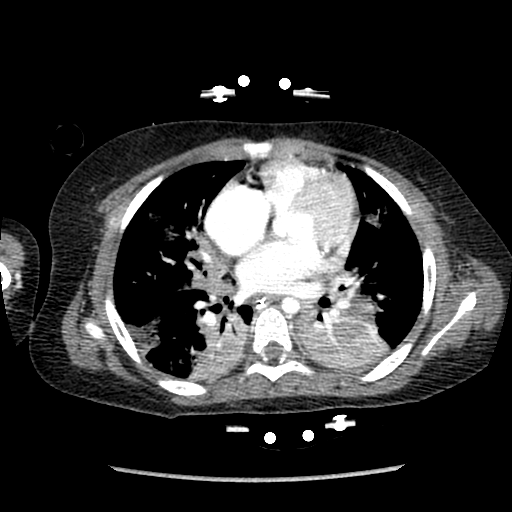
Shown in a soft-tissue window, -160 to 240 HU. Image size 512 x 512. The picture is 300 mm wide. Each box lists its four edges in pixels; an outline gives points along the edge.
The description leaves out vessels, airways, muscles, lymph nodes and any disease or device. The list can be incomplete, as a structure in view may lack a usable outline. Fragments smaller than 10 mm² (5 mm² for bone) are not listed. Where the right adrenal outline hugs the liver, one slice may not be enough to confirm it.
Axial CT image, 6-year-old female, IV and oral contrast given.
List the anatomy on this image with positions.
The right lung is at outline (231, 160) (241, 160) (244, 165) (225, 183) (185, 233) (196, 246) (188, 253) (185, 262) (192, 273) (191, 286) (204, 291) (207, 296) (193, 306) (205, 345) (191, 352) (188, 374) (178, 377) (159, 370) (146, 357) (158, 343) (156, 330) (151, 325) (126, 323) (116, 309) (113, 274) (118, 248) (137, 210) (168, 176) (193, 164); about 48.1 cm² on this slice. Heart: outline (290, 155) (319, 158) (338, 168) (348, 178) (355, 193) (358, 220) (347, 255) (328, 281) (309, 291) (280, 293) (254, 287) (231, 273) (211, 248) (204, 224) (211, 203) (238, 172) (261, 160); about 57.2 cm² on this slice. Esophagus at left=254, top=294, right=274, bottom=309. The spinal canal is at left=264, top=342, right=282, bottom=360. Left lung: outline (346, 165) (363, 171) (389, 195) (408, 221) (421, 250) (421, 308) (409, 332) (393, 347) (378, 332) (376, 303) (362, 291) (358, 274) (346, 267) (360, 220) (354, 188) (341, 168); about 29.3 cm² on this slice. Skeleton: left=1, top=263, right=10, bottom=288; left=86, top=323, right=102, bottom=337; outline (109, 300) (133, 342) (136, 354) (139, 359) (138, 361) (133, 359) (124, 349) (112, 329) (106, 313) (106, 304); outline (157, 178) (160, 178) (159, 183) (147, 195) (131, 216) (127, 224) (124, 227) (122, 227) (122, 218) (132, 200) (145, 186); left=161, top=381, right=204, bottom=395; left=246, top=144, right=269, bottom=152; outline (290, 361) (298, 362) (306, 367) (309, 370) (309, 372) (307, 373) (291, 370) (283, 373) (274, 380) (271, 380) (262, 373) (256, 371) (252, 373) (248, 372) (248, 368) (254, 364) (275, 367); left=253, top=309, right=291, bottom=354; outline (406, 345) (409, 346) (409, 350) (406, 356) (390, 372) (378, 379) (364, 379) (382, 361); outline (367, 168) (378, 173) (393, 184) (403, 196) (411, 211) (407, 212) (404, 210) (388, 192) (368, 174) (366, 171); outline (472, 292) (475, 294) (475, 303) (473, 307) (467, 310) (455, 321) (436, 340) (426, 353) (423, 353) (422, 351) (432, 338) (450, 323) (458, 311) (458, 308) (462, 301); left=423, top=250, right=436, bottom=309. Outer skin contour: outline (185, 120) (359, 122) (398, 132) (431, 153) (510, 247) (510, 298) (485, 365) (461, 383) (421, 401) (340, 413) (316, 411) (268, 415) (258, 412) (253, 415) (159, 417) (82, 399) (47, 383) (35, 369) (24, 342) (17, 344) (9, 321) (5, 293) (1, 290) (0, 243) (4, 224) (9, 221) (22, 224) (38, 247) (38, 285) (32, 306) (35, 318) (43, 306) (51, 278) (55, 242) (48, 228) (50, 211) (70, 173) (91, 151) (120, 134) (153, 124).